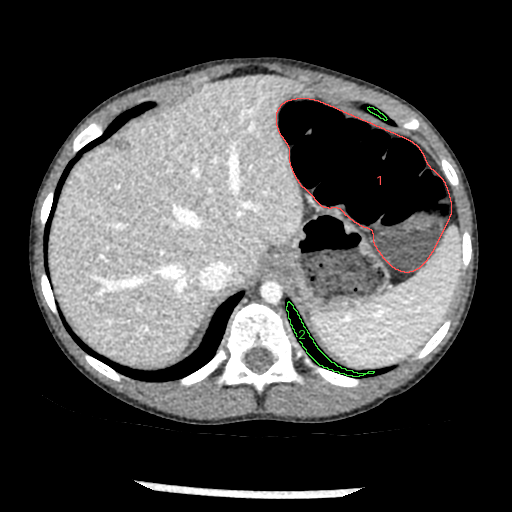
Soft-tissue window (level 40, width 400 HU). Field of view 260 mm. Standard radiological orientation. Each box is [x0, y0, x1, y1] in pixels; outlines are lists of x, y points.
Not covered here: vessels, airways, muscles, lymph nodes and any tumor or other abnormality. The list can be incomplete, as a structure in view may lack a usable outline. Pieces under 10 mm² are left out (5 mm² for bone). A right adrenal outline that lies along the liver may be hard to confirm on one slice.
Pediatric CT, axial slice, boy aged 8, contrast-enhanced.
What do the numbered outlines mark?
1: large intestine
2: left lung
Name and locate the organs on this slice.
Spinal canal: [242, 346, 273, 372]
Right lung: outline 145,103 149,103 150,106 140,113 130,117 108,137 97,142 93,146 89,146 96,139 98,139 121,114 123,114 127,110 131,110; outline 238,293 240,293 241,296 233,306 227,318 223,334 213,356 198,369 182,377 164,381 137,379 120,372 101,358 115,365 130,370 138,370 140,372 157,372 159,370 171,368 183,362 200,347 216,311 229,298; 6.6 cm²
Left lung: outline 288,301 293,305 293,307 297,311 303,325 317,347 332,362 334,362 342,368 352,370 358,373 366,373 368,371 374,372 366,373 359,376 352,376 339,373 337,371 333,371 331,369 319,365 306,352 290,324 288,312 286,310; [367, 106, 387, 120]; 3.2 cm²
Esophagus: [266, 251, 293, 267]; 1.1 cm²
Liver: outline 252,75 286,78 304,86 312,94 283,99 275,109 273,120 287,150 288,166 299,193 301,217 294,233 283,243 270,243 254,269 241,281 231,280 231,266 224,259 215,259 200,270 198,281 209,295 209,300 185,345 172,358 144,365 121,361 103,353 88,343 68,319 52,276 51,233 68,180 85,158 134,122 175,106 209,84; 124.1 cm²
Spleen: outline 452,224 457,227 460,240 457,278 445,311 427,337 405,357 380,366 353,365 333,353 315,330 311,314 357,306 407,281 428,261; 24.0 cm²
Stomach: outline 320,213 336,214 363,234 388,273 388,282 382,291 364,301 340,308 314,309 305,303 296,280 294,243 304,222; 17.7 cm²
Large intestine: outline 296,98 318,100 412,141 443,179 451,201 451,214 433,251 419,268 404,272 392,267 374,245 370,229 354,222 339,208 321,206 300,185 290,166 289,148 276,125 276,112 280,105; 44.5 cm²
Bones: [40, 193, 52, 222]; [41, 275, 55, 311]; [74, 124, 101, 150]; [86, 356, 119, 380]; outline 221,350 223,351 225,358 221,360 216,367 203,379 188,385 182,383 182,380 184,378 206,365; outline 250,304 266,306 281,319 283,330 291,345 291,365 300,381 294,379 266,382 261,389 258,389 253,382 229,384 225,380 220,381 231,356 227,344 232,322 235,315 with a hole 257,344 265,345 278,357 278,360 260,375 249,370 240,360 244,351; outline 319,368 328,370 348,378 352,378 356,380 357,383 354,386 349,387 333,384 321,375 317,370; [404, 119, 418, 129]; outline 446,322 449,322 449,326 446,334 441,341 429,353 423,357 418,357 419,353 430,338; [442, 159, 458, 185]; [461, 233, 471, 265]
Skin surface: outline 244,57 276,57 307,62 353,76 398,96 418,110 441,135 459,162 471,193 477,226 477,273 471,302 457,335 436,364 415,384 366,411 344,419 323,423 256,420 194,425 145,412 98,386 72,362 52,333 34,291 30,265 34,206 52,163 76,126 97,106 141,82 204,62